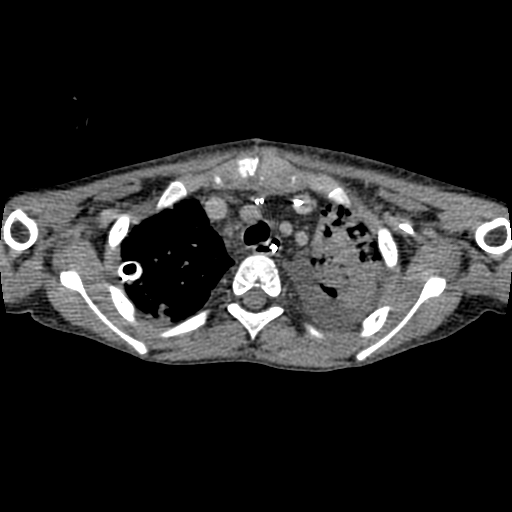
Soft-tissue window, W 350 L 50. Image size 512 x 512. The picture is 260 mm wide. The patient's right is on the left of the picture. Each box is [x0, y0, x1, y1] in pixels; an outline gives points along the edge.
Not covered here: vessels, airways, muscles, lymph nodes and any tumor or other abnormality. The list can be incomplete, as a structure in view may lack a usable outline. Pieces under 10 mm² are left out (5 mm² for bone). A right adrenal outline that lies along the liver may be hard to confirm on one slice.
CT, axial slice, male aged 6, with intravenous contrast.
Structures:
| Structure | Location |
|---|---|
| Spinal canal | [243, 287, 266, 309] |
| Right lung | outline 184,200 198,202 233,262 200,308 173,320 165,312 163,304 153,312 145,311 128,295 126,288 138,280 144,270 138,261 122,257 122,243 143,221 172,209; [125, 264, 135, 272] |
| Esophagus | [252, 235, 282, 256] |
| Bones | [3, 209, 37, 250]; outline 68,271 74,271 79,276 86,295 99,312 119,331 132,339 142,343 145,348 145,352 141,353 138,351 103,321 77,290 69,288 61,282 60,274 62,272; [109, 216, 129, 246]; outline 111,286 117,288 132,305 132,321 126,319 115,306 110,291; [158, 182, 185, 205]; [163, 313, 204, 336]; outline 231,304 236,304 244,311 252,314 265,312 273,307 279,307 282,311 280,314 261,327 257,331 257,335 255,335 252,339 250,331 228,310 228,306; [233, 255, 279, 296]; [239, 157, 257, 175]; [329, 188, 342, 201]; outline 432,277 442,278 445,281 445,286 442,291 436,296 430,296 425,299 416,308 406,322 385,342 363,358 359,359 358,355 361,352 376,344 398,326 419,299 426,282; outline 386,306 388,307 387,314 379,329 368,336 362,335 362,332 364,330 363,323 365,319 376,310; [378, 230, 397, 266]; [475, 217, 510, 254] |
| Skin surface | outline 242,139 267,139 357,154 498,200 510,211 510,300 501,309 442,339 374,363 331,371 286,370 244,362 173,365 147,361 91,339 48,327 11,310 1,300 1,210 13,195 35,186 65,182 192,148 |